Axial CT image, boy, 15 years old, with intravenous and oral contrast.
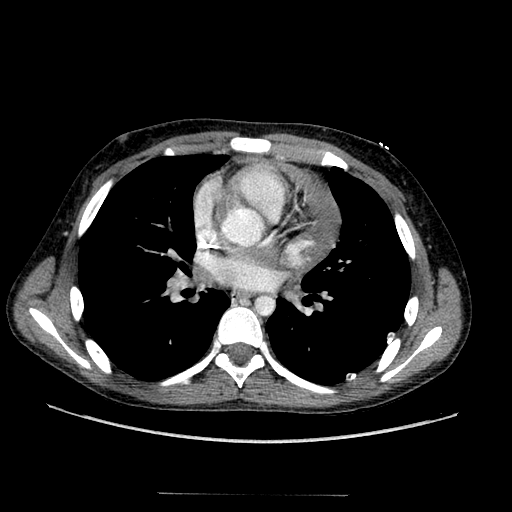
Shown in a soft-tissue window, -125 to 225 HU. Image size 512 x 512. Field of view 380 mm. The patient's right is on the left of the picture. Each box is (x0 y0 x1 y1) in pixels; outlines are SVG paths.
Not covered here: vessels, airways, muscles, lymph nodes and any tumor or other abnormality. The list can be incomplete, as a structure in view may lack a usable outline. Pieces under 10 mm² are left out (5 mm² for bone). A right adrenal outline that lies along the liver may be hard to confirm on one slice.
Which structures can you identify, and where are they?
Right lung: outline M198 154L224 156L226 159L206 173L193 188L191 222L195 249L190 258L185 259L172 247L164 251L148 249L138 243L134 247L160 257L166 256L175 264L159 298L166 296L173 304H196L203 294L218 290L227 297L229 304L219 316L207 348L196 361L166 377L141 379L119 367L86 326L84 296L78 276L82 243L104 201L125 176L155 158Z with a hole M168 215L172 218L175 235L149 223H164Z; (185 291 191 295); about 117.9 cm² on this slice
Heart: outline M244 158L271 159L290 164L311 177L324 198L325 227L315 256L297 278L273 289L215 280L204 268L197 250L193 204L198 187L220 167Z; about 79.0 cm² on this slice
Spinal canal: (229 341 252 362)
Esophagus: (231 290 251 298)
Left lung: outline M333 168H339L344 174L366 184L387 207L409 265V292L399 325L385 335L383 350L364 367L348 371L340 381L318 383L295 373L278 358L266 324L280 299L308 317L315 312L322 314L324 301L334 299L326 289L306 291L302 285L304 277L326 259L340 241L344 210L330 187L329 176Z with a hole M339 257L353 261L338 264L335 261Z; about 90.1 cm² on this slice
Skeleton: outline M30 308H33L45 315L52 323L61 340L73 352L87 361L89 367H84L80 364L52 334L47 332L30 313Z; (70 287 83 319); outline M108 182L110 183V185L94 217L83 232L79 233L80 222L87 205L100 188Z; outline M89 340L94 342L105 354L109 363L110 370L108 372L104 371L99 367L89 354L86 347V342Z; outline M212 351L215 353L208 363L201 370L188 377L186 379V382L180 381L167 385L163 384L165 381L201 362Z; (166 148 173 154); outline M235 307L246 308L254 314L259 323L261 340L265 344L267 353L275 362L297 377L331 391L316 392L293 383L273 368L265 353L258 346L243 341H235L232 343L220 342L218 347L215 346V343L219 341V327L223 316Z; outline M221 353H224L228 357V361L233 366L236 367L244 368L257 354L262 358L263 365L253 370L246 377L240 387L237 382L216 363V357Z; (232 138 270 152); outline M326 152H329L340 158L346 164V167L344 168L337 165L322 164V159Z; outline M396 339L399 340V347L396 354L385 368L378 371L377 370L379 362L389 345L388 343L390 340L393 341Z; outline M438 326L441 328V333L439 337L430 346L424 348L414 355L398 372L389 379L384 381L381 379L384 374L406 361L419 347L426 334L430 330Z; outline M398 215L406 223L412 236L415 252L413 257L407 252L404 247L396 228L395 219Z; (404 297 418 325)
Outer skin contour: outline M193 118L290 122L333 128L382 145L407 168L443 221L459 254L469 288V331L457 356L442 375L390 403L337 415L233 410L221 413L152 411L120 405L89 391L44 363L19 341L8 318L10 289L82 168L98 151L122 134Z